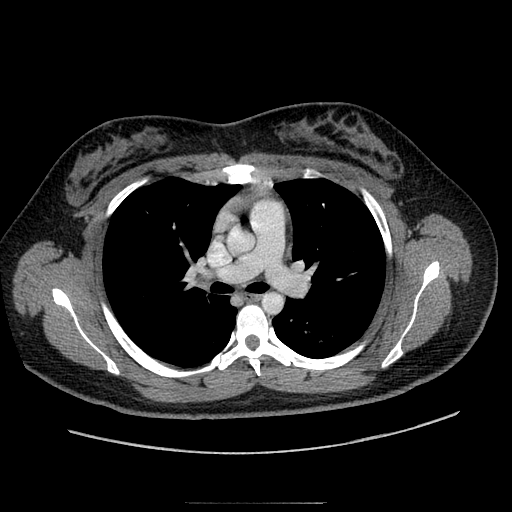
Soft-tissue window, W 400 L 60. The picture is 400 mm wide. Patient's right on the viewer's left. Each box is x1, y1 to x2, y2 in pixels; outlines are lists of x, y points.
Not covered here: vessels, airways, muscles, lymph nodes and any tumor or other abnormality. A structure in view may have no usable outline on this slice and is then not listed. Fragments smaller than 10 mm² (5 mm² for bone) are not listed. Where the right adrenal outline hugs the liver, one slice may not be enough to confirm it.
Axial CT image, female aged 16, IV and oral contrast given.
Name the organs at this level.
Right breast, right lung, heart, esophagus, spinal canal, left breast and left lung.
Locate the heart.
Outline [247, 191, 267, 192, 279, 198, 285, 204, 291, 221, 291, 240, 285, 257, 275, 268, 261, 275, 248, 275, 232, 269, 217, 253, 212, 242, 213, 225, 220, 209, 233, 196].
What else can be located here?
Right breast: outline [150, 115, 205, 122, 214, 129, 216, 144, 209, 151, 169, 155, 134, 165, 110, 179, 73, 213, 61, 213, 52, 207, 47, 195, 48, 177, 55, 162, 73, 142, 103, 122]
Right lung: outline [168, 178, 179, 178, 206, 187, 219, 184, 238, 187, 217, 210, 207, 248, 196, 259, 192, 258, 178, 233, 176, 223, 171, 223, 187, 263, 183, 276, 177, 280, 184, 284, 181, 290, 186, 292, 198, 288, 209, 303, 208, 296, 214, 293, 211, 286, 215, 282, 226, 284, 231, 290, 219, 295, 228, 296, 229, 304, 236, 310, 235, 323, 223, 348, 208, 361, 189, 367, 154, 357, 136, 343, 118, 320, 104, 285, 104, 242, 112, 215, 133, 192]
Esophagus: x1=243 y1=293 x2=259 y2=303
Spinal canal: x1=246 y1=335 x2=259 y2=349
Left breast: outline [319, 101, 363, 106, 397, 128, 421, 155, 422, 166, 416, 181, 407, 187, 397, 187, 343, 159, 265, 150, 250, 142, 247, 129, 257, 115, 274, 108]
Left lung: outline [312, 179, 328, 180, 361, 202, 375, 222, 385, 255, 383, 288, 371, 320, 354, 341, 326, 357, 299, 353, 276, 334, 272, 322, 287, 299, 302, 300, 307, 296, 312, 277, 320, 264, 317, 259, 308, 266, 302, 258, 292, 257, 292, 215, 275, 186, 291, 180] with a hole [351, 271, 356, 271, 357, 273, 345, 278, 344, 277]
Skeleton: outline [54, 288, 61, 290, 68, 297, 73, 312, 77, 318, 79, 327, 87, 338, 115, 364, 118, 373, 114, 373, 108, 370, 106, 360, 80, 333, 74, 318, 69, 310, 57, 304, 53, 300, 52, 290]; outline [104, 308, 111, 314, 128, 338, 150, 358, 170, 370, 177, 372, 194, 373, 190, 373, 188, 375, 179, 377, 162, 376, 141, 365, 123, 348, 113, 334, 108, 325]; outline [144, 180, 145, 181, 143, 183, 132, 190, 110, 213, 107, 214, 110, 202, 115, 196, 131, 184, 141, 182]; outline [249, 305, 257, 306, 265, 316, 267, 327, 272, 328, 275, 336, 284, 345, 301, 356, 320, 360, 345, 354, 358, 347, 359, 350, 345, 363, 323, 370, 300, 367, 291, 361, 289, 365, 285, 365, 274, 357, 263, 353, 257, 358, 259, 375, 246, 355, 237, 357, 222, 370, 216, 365, 210, 370, 199, 371, 209, 366, 217, 355, 221, 357, 237, 345, 238, 341, 234, 339, 227, 346, 232, 333, 234, 335, 238, 329, 239, 313] with a hole [250, 334, 256, 335, 260, 340, 259, 346, 254, 351, 245, 345, 245, 338]; x1=223 y1=164 x2=255 y2=183; x1=303 y1=168 x2=327 y2=177; outline [363, 191, 365, 191, 375, 200, 383, 212, 387, 228, 389, 231, 391, 251, 388, 250, 376, 220, 365, 202, 365, 194]; outline [435, 261, 439, 264, 439, 273, 437, 277, 432, 279, 425, 286, 418, 296, 417, 305, 415, 309, 415, 316, 400, 344, 402, 352, 401, 355, 387, 365, 382, 366, 384, 360, 399, 341, 402, 331, 405, 330, 409, 325, 414, 313, 414, 301, 422, 287, 423, 273, 425, 269, 432, 262]
Outer skin contour: outline [305, 102, 347, 102, 377, 113, 406, 135, 462, 188, 485, 217, 497, 250, 497, 287, 485, 325, 461, 359, 434, 379, 383, 401, 317, 413, 233, 419, 162, 419, 120, 413, 66, 393, 27, 367, 14, 338, 2, 296, 0, 239, 57, 159, 74, 141, 92, 128, 115, 118, 162, 115, 224, 123]